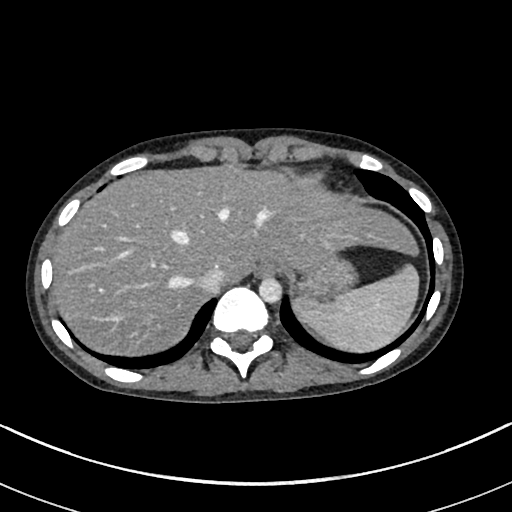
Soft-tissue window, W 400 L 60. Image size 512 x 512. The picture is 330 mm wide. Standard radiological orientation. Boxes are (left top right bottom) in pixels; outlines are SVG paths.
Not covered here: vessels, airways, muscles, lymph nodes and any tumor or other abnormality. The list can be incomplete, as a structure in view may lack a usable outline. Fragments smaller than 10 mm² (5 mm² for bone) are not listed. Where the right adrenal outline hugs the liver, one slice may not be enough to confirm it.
Axial CT image, 5 y, boy, contrast given.
Structures:
Liver: outline M196 170H261L285 174L298 192L312 200L368 208L390 216L409 232L418 253L414 256L375 245L355 244L336 251L305 273L287 265L256 261L242 278L223 285L205 299L193 314L185 333L173 344L158 351L134 355L114 354L89 346L71 330L56 300L54 260L62 233L91 199L116 182L142 174Z
Right lung: outline M211 300H213L215 304L205 327L189 349L178 358L153 367L130 368L119 367L105 361L100 357L116 356L122 358H142L159 354L173 348L185 338L200 309Z
Spinal canal: outline M238 330H244L250 334L252 338L250 344L245 347H237L232 344L230 339L231 335Z
Esophagus: (254 267 276 277)
Left lung: outline M284 301H286L289 306L293 317L311 338L318 344L340 352L342 354L359 356L362 354H371L373 352L376 353L393 344L400 337L404 335L405 336L400 342L389 347L380 354L362 361H340L337 359H333L309 349L297 341L290 334L283 325L280 318V309Z; outline M359 170H368L386 176L399 185L409 195V197L423 212V217L430 236L429 246L420 228L401 209L389 201L371 195L366 190L356 173Z
Spleen: outline M405 264L412 265L417 272L415 303L399 331L374 349L352 351L336 346L304 322L292 304L298 297L317 302L333 300L341 294L388 278Z
Heart: outline M312 165L333 166L343 170L350 178L352 185L351 191L347 195L337 199H317L305 194L295 185L293 175L297 169Z
Stomach: outline M333 256L346 260L354 267L358 274L357 281L341 293L329 297H315L297 293V284Z
Skeleton: outline M45 260H48L52 267V278L49 285L46 288L44 287L41 279V267Z; outline M53 320L58 321L64 327L69 335L72 344L71 347L65 344L54 331L52 327Z; outline M73 200H77L79 202L78 208L70 219L66 223L61 225L58 220L60 214L62 210Z; outline M107 368H118L127 370L139 374L141 377L137 381L122 382L110 377L105 372Z; outline M130 158H144L146 162L141 167L131 171L118 174H113L111 172V170L117 164Z; outline M263 335H266L271 339V347L266 352L257 355L249 363L244 377L242 376L238 367L231 359L224 355L216 353L211 348V343L215 338L218 337L222 339L233 352L244 354L251 351L253 349L254 342L257 341Z; outline M234 288H246L253 292L263 303L267 314V321L260 329L249 331L244 328H239L234 331H224L215 326L214 315L218 303L227 292Z; (360 155 381 169); outline M397 349L400 351L399 355L385 367L371 373H361L362 370L368 368L382 356Z; outline M411 188L418 190L426 196L431 205V209L429 211H425L414 200L409 191Z; (426 291 440 318); (433 238 443 263)
Outer skin contour: outline M232 128H299L350 136L393 156L431 188L457 233L463 260V282L449 327L420 361L378 383L330 395L239 403H186L99 389L76 376L46 348L30 316L26 270L34 238L54 205L95 166L134 144L173 134Z